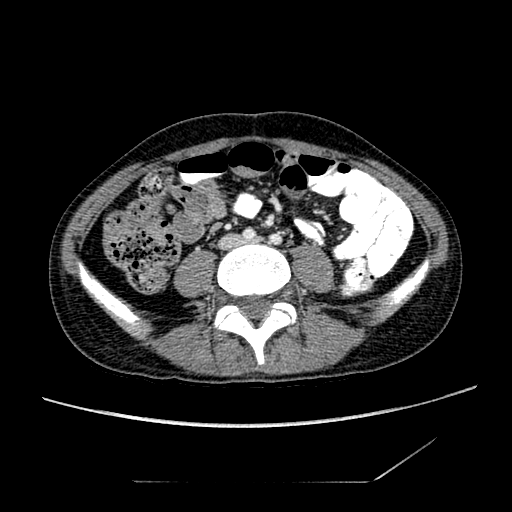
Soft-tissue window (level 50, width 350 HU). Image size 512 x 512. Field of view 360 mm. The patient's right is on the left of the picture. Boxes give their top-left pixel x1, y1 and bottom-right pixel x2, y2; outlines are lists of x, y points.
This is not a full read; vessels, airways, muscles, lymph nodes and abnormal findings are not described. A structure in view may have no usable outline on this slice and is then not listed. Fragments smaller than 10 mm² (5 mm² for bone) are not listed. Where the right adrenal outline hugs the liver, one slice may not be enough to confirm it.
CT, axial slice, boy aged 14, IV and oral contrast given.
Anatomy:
- Small intestine: outline [249, 140, 263, 142, 274, 150, 284, 148, 336, 158, 376, 178, 400, 198, 411, 213, 412, 232, 400, 257, 380, 277, 376, 277, 362, 255, 343, 262, 335, 261, 331, 254, 333, 245, 341, 243, 355, 227, 339, 215, 338, 205, 343, 195, 325, 196, 309, 189, 297, 199, 287, 199, 276, 184, 281, 167, 279, 163, 266, 174, 250, 179, 231, 172, 218, 176, 215, 179, 217, 184, 228, 200, 240, 192, 247, 192, 262, 201, 259, 210, 253, 218, 227, 211, 211, 222, 197, 241, 183, 243, 172, 225, 174, 213, 182, 207, 170, 197, 172, 186, 180, 181, 176, 173, 177, 161, 197, 154, 227, 150]; x1=293 y1=218 x2=325 y2=246
- Large intestine: outline [160, 166, 169, 166, 173, 172, 167, 194, 171, 208, 169, 224, 181, 244, 181, 251, 170, 270, 167, 287, 160, 293, 147, 295, 133, 289, 126, 274, 108, 260, 102, 246, 101, 229, 110, 213, 123, 210, 137, 198, 143, 177]; x1=339 y1=257 x2=376 y2=295
- Skeleton: outline [80, 265, 91, 279, 97, 282, 108, 293, 123, 304, 137, 319, 135, 319, 132, 322, 125, 320, 114, 313, 98, 299, 83, 283, 82, 277, 80, 275]; outline [279, 302, 289, 304, 293, 307, 296, 314, 295, 319, 293, 322, 291, 321, 275, 330, 264, 342, 263, 363, 258, 362, 253, 347, 243, 336, 232, 331, 221, 329, 215, 324, 218, 311, 225, 306, 234, 305, 249, 324, 254, 329, 257, 329, 269, 316, 269, 313, 273, 309, 273, 305]; outline [262, 246, 272, 248, 284, 257, 289, 267, 289, 279, 281, 287, 269, 293, 236, 295, 225, 290, 218, 283, 217, 275, 222, 260, 236, 248, 253, 249]; outline [426, 262, 427, 268, 424, 272, 423, 277, 411, 291, 401, 298, 397, 303, 395, 303, 393, 301, 394, 298, 392, 294, 404, 283, 411, 279]
- Outer skin contour: outline [263, 112, 300, 112, 335, 122, 403, 166, 440, 199, 455, 225, 461, 248, 461, 285, 446, 326, 421, 352, 390, 367, 305, 381, 221, 383, 220, 387, 205, 387, 177, 379, 127, 375, 91, 361, 65, 334, 50, 295, 50, 246, 67, 207, 100, 173, 144, 139, 167, 126, 208, 114]